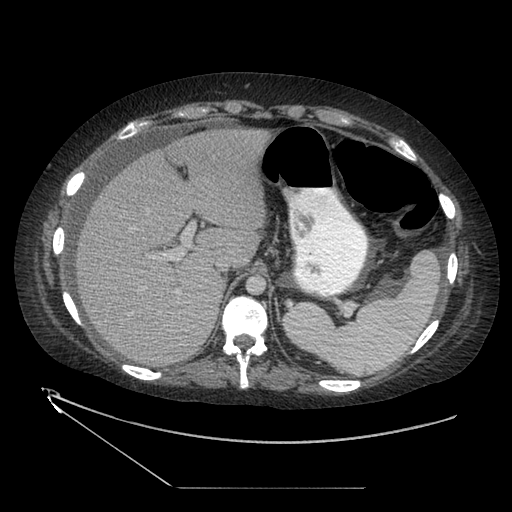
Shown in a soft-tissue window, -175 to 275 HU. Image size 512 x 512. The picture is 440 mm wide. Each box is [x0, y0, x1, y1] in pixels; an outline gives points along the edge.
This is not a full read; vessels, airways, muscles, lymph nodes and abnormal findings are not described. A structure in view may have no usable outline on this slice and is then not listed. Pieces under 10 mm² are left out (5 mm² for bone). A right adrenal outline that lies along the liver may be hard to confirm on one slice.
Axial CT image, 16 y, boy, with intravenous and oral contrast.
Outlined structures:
The spinal canal is at [234, 334, 253, 351]. The liver is at outline 220,128 269,132 258,157 265,207 259,243 245,263 227,270 217,317 200,348 174,364 160,367 141,365 112,349 98,334 82,306 75,275 78,238 95,199 124,167 164,144. Spleen: outline 422,250 431,251 439,267 440,279 433,306 412,344 384,369 367,376 347,375 314,353 298,347 286,335 282,316 301,302 319,306 339,328 353,321 363,305 396,299 409,279 412,259. Stomach at outline 291,125 313,126 324,136 333,181 369,237 371,261 365,277 359,286 341,295 325,298 310,295 299,289 292,277 294,250 284,196 261,170 267,144 278,131. Large intestine at outline 344,137 381,146 421,167 430,176 439,200 439,210 423,231 409,238 399,237 394,232 395,219 392,216 365,212 347,197 332,161 332,149. Skeleton: [52, 227, 64, 254]; outline 64,292 68,293 72,299 78,312 78,316 81,322 80,323 78,323 68,311 63,300; [66, 172, 84, 195]; outline 132,122 137,131 134,134 121,139 118,136; outline 125,364 147,368 152,372 159,372 160,376 152,380 144,380 137,378 129,374 122,368; outline 240,297 253,300 264,307 267,319 265,329 260,334 267,348 259,355 251,352 249,354 246,368 248,380 246,387 240,386 240,363 236,354 228,354 223,349 226,334 221,323 227,305 235,298 with a hole 241,333 247,333 256,337 254,344 246,352 247,354 244,358 241,356 239,348 233,342 233,339; [319, 379, 360, 392]; outline 399,140 402,140 413,152 415,156 414,160 409,159 396,150 392,142; outline 434,320 437,320 438,324 432,335 414,352 409,352 415,345 415,342 421,335 421,333; [439, 194, 455, 218]; [447, 253, 458, 283]. The outer skin contour is at outline 215,72 291,74 361,90 411,115 451,153 483,203 495,236 499,260 499,296 495,316 479,351 464,369 448,379 386,401 336,409 290,411 259,405 169,401 142,395 71,369 39,345 24,320 18,302 14,248 24,206 41,173 77,128 116,100 163,82.